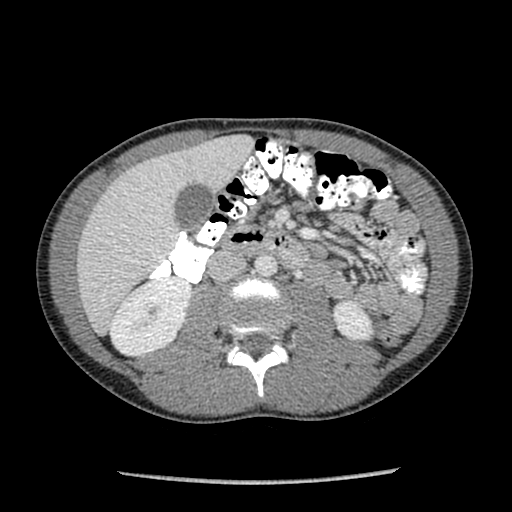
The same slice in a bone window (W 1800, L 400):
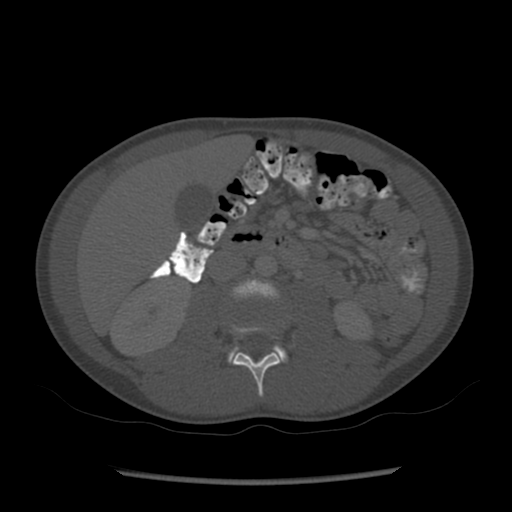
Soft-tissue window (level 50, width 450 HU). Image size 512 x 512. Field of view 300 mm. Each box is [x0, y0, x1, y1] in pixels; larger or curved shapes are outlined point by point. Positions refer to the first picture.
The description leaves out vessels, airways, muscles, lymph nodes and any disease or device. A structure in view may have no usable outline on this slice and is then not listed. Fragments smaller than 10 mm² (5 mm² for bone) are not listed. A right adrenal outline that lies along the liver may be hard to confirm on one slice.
Axial CT, boy aged 12, IV and oral contrast given.
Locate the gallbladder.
At [173, 184, 214, 230]; 5.0 cm².
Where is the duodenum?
Outline 246,221 260,224 270,229 282,229 292,233 310,251 311,255 308,262 302,267 290,267 266,254 246,256 224,249 221,246 221,237 224,232 230,226; 9.0 cm².
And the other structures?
- Liver: outline 231,134 248,134 253,138 246,156 216,191 202,182 187,183 179,190 171,210 178,230 173,246 116,305 105,333 97,334 82,304 76,258 84,224 100,195 121,174 146,159; [276, 138, 299, 146]; 49.4 cm²
- Right kidney: outline 168,276 181,278 191,286 186,317 176,332 176,337 165,346 142,355 122,354 114,347 110,338 110,326 116,310 132,292 146,282; 16.2 cm²
- Large intestine: outline 257,137 270,138 287,146 347,154 371,164 389,176 396,197 370,199 361,209 323,211 308,202 283,177 275,177 248,211 222,232 199,282 193,283 178,274 150,278 150,274 171,253 180,232 195,232 207,221 214,210 217,192 249,156; [375, 319, 401, 348]; 38.7 cm²
- Small intestine: outline 389,199 395,200 400,209 410,209 415,213 420,222 418,233 426,242 423,259 427,282 423,310 417,324 402,332 396,330 389,318 353,300 333,297 313,283 305,272 314,251 318,250 334,257 345,278 356,286 374,280 390,280 392,274 380,256 326,216 328,212 338,210 363,212 375,203; 29.6 cm²
- Left kidney: [333, 302, 373, 341]; 4.1 cm²
- Bones: outline 275,346 278,346 284,350 286,354 286,359 275,365 270,366 265,371 262,381 263,393 260,395 258,393 256,381 251,372 245,366 235,365 231,363 228,360 228,355 234,349 237,349 240,352 248,355 255,362 257,362 268,354; [233, 280, 276, 297]
- Skin surface: outline 212,117 316,118 354,126 413,157 432,173 453,200 471,247 471,290 465,313 442,351 415,377 381,401 356,413 323,421 267,417 224,423 172,421 143,411 105,389 69,357 52,333 38,296 36,257 44,223 61,192 97,157 144,130 177,120